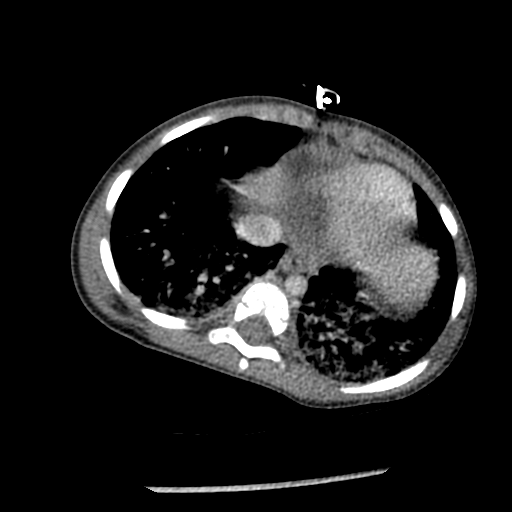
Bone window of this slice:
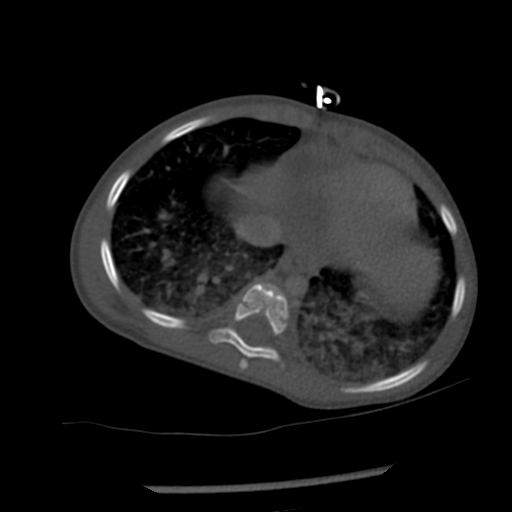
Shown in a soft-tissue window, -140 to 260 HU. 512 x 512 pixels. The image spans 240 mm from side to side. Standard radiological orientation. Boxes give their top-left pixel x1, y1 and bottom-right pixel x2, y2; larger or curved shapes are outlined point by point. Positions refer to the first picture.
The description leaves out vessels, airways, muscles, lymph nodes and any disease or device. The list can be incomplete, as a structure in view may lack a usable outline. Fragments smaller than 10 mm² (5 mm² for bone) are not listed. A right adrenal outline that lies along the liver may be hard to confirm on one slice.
Axial CT, 2 y, girl, IV and oral contrast given.
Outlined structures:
- Spinal canal: x1=239 y1=315 x2=271 y2=345
- Right lung: outline [239, 114, 283, 121, 299, 129, 297, 147, 287, 157, 236, 186, 239, 233, 254, 244, 281, 243, 285, 246, 285, 253, 275, 268, 254, 279, 224, 306, 202, 317, 178, 316, 147, 307, 125, 288, 114, 264, 108, 226, 116, 202, 134, 170, 153, 150, 198, 127]
- Left lung: outline [415, 186, 424, 190, 435, 204, 459, 255, 460, 271, 444, 332, 427, 355, 392, 375, 353, 382, 319, 373, 300, 351, 295, 330, 300, 299, 308, 279, 319, 268, 338, 264, 356, 271, 378, 300, 398, 309, 417, 306, 433, 287, 437, 277, 436, 258, 413, 237]
- Heart: outline [356, 165, 389, 166, 407, 178, 413, 191, 413, 205, 406, 229, 381, 250, 365, 258, 347, 257, 331, 249, 324, 240, 321, 224, 321, 201, 327, 181, 335, 172]
- Esophagus: x1=279 y1=249 x2=307 y2=274
- Liver: x1=240 y1=166 x2=286 y2=201; outline [400, 238, 414, 240, 429, 248, 435, 255, 439, 268, 437, 281, 427, 301, 419, 310, 410, 314, 396, 313, 385, 307, 373, 292, 367, 278, 370, 263]
- Bones: outline [102, 240, 105, 240, 108, 243, 112, 262, 118, 278, 119, 290, 116, 289, 109, 280, 102, 264, 100, 256, 100, 243]; x1=106 y1=171 x2=130 y2=210; outline [145, 309, 154, 310, 169, 316, 179, 318, 182, 321, 183, 326, 180, 328, 167, 328, 158, 325, 151, 321, 144, 314, 143, 310]; outline [203, 117, 207, 117, 209, 119, 197, 127, 177, 137, 165, 142, 162, 141, 163, 137, 174, 128, 191, 120]; outline [218, 328, 230, 328, 234, 330, 248, 345, 272, 348, 276, 351, 279, 357, 278, 360, 276, 361, 261, 357, 248, 357, 244, 355, 235, 346, 226, 341, 218, 343, 211, 342, 209, 339, 209, 334, 212, 330]; outline [258, 282, 268, 283, 275, 286, 285, 296, 288, 305, 288, 317, 285, 320, 287, 324, 284, 330, 279, 334, 274, 333, 268, 320, 264, 316, 256, 313, 240, 320, 236, 320, 234, 318, 236, 307, 242, 300, 242, 296, 250, 285]; x1=240 y1=360 x2=246 y2=367; outline [420, 362, 426, 363, 424, 368, 417, 375, 399, 386, 382, 391, 373, 392, 351, 393, 345, 392, 343, 390, 343, 388, 366, 386, 379, 380, 394, 376, 402, 371, 415, 366]; x1=440 y1=205 x2=457 y2=234; x1=452 y1=277 x2=465 y2=316
- Skin surface: outline [251, 95, 329, 105, 343, 114, 373, 124, 415, 150, 447, 190, 473, 257, 475, 304, 459, 350, 441, 374, 419, 391, 402, 399, 358, 407, 309, 407, 259, 385, 136, 343, 100, 322, 82, 302, 71, 271, 72, 237, 82, 208, 110, 166, 136, 141, 171, 118, 217, 100]